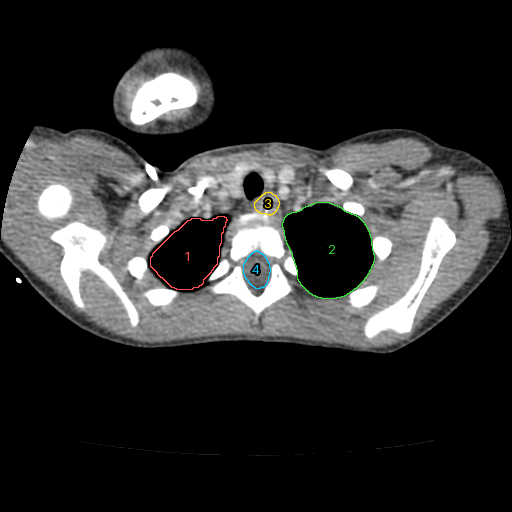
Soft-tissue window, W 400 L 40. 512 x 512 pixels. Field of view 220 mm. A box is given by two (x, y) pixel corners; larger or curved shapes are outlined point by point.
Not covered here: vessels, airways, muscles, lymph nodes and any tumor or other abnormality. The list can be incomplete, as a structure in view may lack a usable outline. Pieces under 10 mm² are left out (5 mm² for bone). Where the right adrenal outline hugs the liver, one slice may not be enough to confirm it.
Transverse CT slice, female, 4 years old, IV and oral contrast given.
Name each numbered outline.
1: right lung
2: left lung
3: esophagus
4: spinal canal
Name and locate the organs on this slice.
- Spinal canal: (243, 250)-(270, 288)
- Right lung: outline (217, 216) (224, 216) (227, 219) (221, 234) (217, 264) (198, 287) (192, 289) (171, 287) (150, 266) (152, 253) (187, 220) (191, 218) (211, 220)
- Left lung: outline (315, 202) (329, 202) (358, 216) (371, 237) (374, 254) (371, 269) (356, 288) (341, 297) (317, 297) (300, 284) (285, 240) (284, 217)
- Esophagus: (254, 192)-(279, 215)
- Skeleton: (38, 185)-(71, 217); outline (74, 222) (82, 223) (104, 236) (105, 241) (99, 251) (97, 261) (111, 273) (135, 308) (138, 318) (135, 325) (132, 324) (128, 311) (120, 297) (99, 275) (89, 268) (80, 271) (78, 282) (79, 296) (83, 305) (79, 306) (74, 301) (60, 270) (65, 253) (64, 248) (51, 238) (55, 232); (128, 257)-(146, 278); (130, 73)-(196, 124); (139, 187)-(168, 212); (145, 288)-(175, 305); (151, 225)-(168, 241); (210, 260)-(228, 279); outline (275, 264) (279, 266) (290, 290) (285, 295) (257, 313) (237, 296) (230, 293) (218, 293) (213, 289) (216, 285) (229, 276) (233, 272) (234, 268) (238, 266) (241, 269) (242, 279) (246, 287) (252, 295) (258, 297) (264, 292) (268, 285) (271, 279) (272, 267); (231, 226)-(284, 260); (240, 214)-(258, 223); (284, 257)-(296, 274); (326, 169)-(352, 189); (343, 202)-(364, 215); (350, 286)-(376, 307); outline (436, 217) (442, 219) (453, 232) (455, 243) (441, 259) (436, 274) (416, 309) (409, 331) (398, 332) (387, 328) (368, 337) (365, 332) (368, 321) (374, 315) (401, 299) (417, 279) (425, 242) (433, 219); (373, 237)-(391, 259)
- Outer skin contour: outline (158, 49) (180, 50) (197, 59) (209, 76) (213, 100) (208, 115) (196, 127) (140, 141) (141, 150) (153, 162) (170, 166) (204, 150) (235, 144) (279, 142) (319, 147) (375, 130) (410, 130) (467, 152) (489, 167) (510, 207) (507, 211) (510, 249) (472, 293) (441, 322) (411, 343) (387, 352) (259, 341) (139, 347) (111, 341) (79, 327) (51, 306) (1, 256) (1, 206) (30, 138) (43, 129) (110, 127) (114, 121) (114, 93) (120, 78) (138, 56)